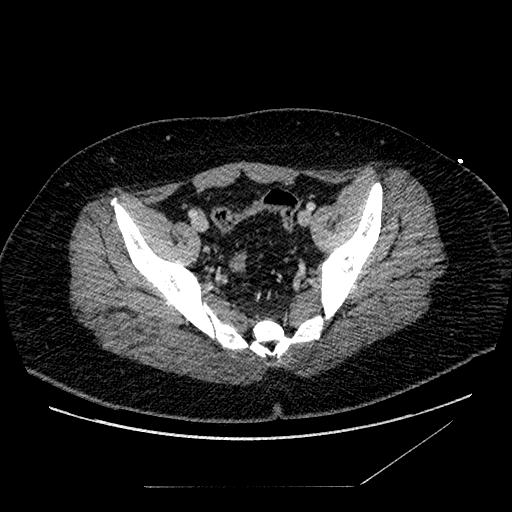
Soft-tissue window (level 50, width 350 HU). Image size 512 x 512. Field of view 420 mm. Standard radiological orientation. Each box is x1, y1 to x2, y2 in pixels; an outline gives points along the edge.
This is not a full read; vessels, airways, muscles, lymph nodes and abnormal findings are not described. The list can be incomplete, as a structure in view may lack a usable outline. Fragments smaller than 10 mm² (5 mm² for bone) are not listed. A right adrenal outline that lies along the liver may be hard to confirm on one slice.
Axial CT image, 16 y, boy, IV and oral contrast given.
Outlined structures:
| Structure | Location |
|---|---|
| Large intestine | outline [271, 187, 283, 187, 289, 189, 300, 199, 299, 204, 293, 213, 294, 226, 291, 232, 289, 233, 286, 231, 281, 217, 274, 210, 263, 211, 246, 217, 226, 231, 218, 228, 212, 221, 210, 213, 216, 206, 224, 206, 232, 211, 242, 210, 252, 204]; x1=228 y1=248 x2=247 y2=274 |
| Skeleton | outline [114, 201, 125, 210, 148, 247, 158, 257, 180, 263, 193, 275, 199, 285, 201, 301, 221, 324, 229, 326, 241, 337, 246, 343, 245, 347, 227, 347, 215, 336, 201, 330, 168, 303, 165, 296, 140, 272, 132, 262, 126, 247, 116, 219]; outline [316, 317, 322, 318, 319, 335, 316, 338, 306, 341, 297, 341, 292, 343, 279, 355, 274, 353, 259, 355, 250, 347, 251, 344, 256, 340, 254, 328, 260, 322, 270, 321, 277, 324, 282, 329, 283, 334, 287, 338, 291, 338, 303, 323] with a hole [268, 341, 272, 341, 275, 344, 275, 347, 272, 351, 263, 345]; outline [375, 184, 381, 187, 381, 214, 377, 240, 347, 295, 339, 307, 330, 316, 327, 316, 322, 302, 322, 266, 331, 253, 356, 231, 370, 190] |
| Outer skin contour | outline [274, 108, 331, 110, 388, 124, 462, 163, 494, 191, 509, 215, 511, 272, 509, 296, 491, 350, 438, 379, 364, 409, 319, 419, 273, 421, 260, 425, 196, 425, 135, 415, 94, 403, 33, 375, 20, 354, 8, 318, 1, 290, 0, 251, 53, 172, 83, 148, 131, 126, 169, 118, 231, 116] |